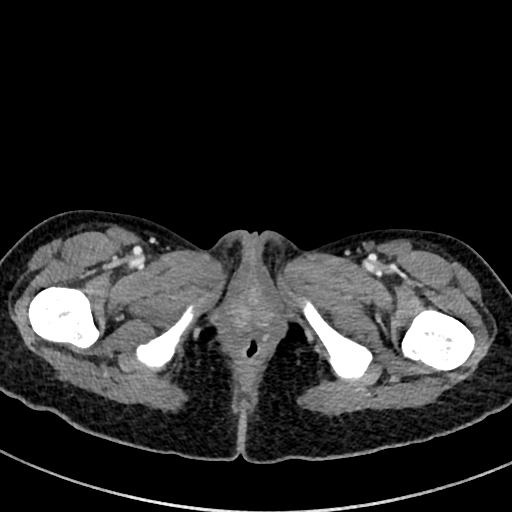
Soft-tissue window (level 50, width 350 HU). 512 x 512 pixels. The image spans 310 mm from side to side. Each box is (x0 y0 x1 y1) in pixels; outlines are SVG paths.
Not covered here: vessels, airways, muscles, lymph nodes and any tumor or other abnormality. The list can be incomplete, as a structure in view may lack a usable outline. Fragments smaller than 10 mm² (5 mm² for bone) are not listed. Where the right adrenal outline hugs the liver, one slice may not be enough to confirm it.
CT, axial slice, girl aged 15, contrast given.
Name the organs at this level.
Right proximal femur, rectum and left proximal femur.
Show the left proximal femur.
Outline M426 311L438 312L453 318L463 324L472 334L474 346L459 366L443 370L428 365L420 359H413L404 355L401 346L404 336L414 319Z.
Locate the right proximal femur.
Outline M52 287L75 289L86 297L93 325L98 331L97 337L91 344L80 346L69 341L46 339L35 332L29 317L30 304L40 292Z.
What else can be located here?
- Rectum: outline M250 334L258 336L264 343L263 350L260 356L254 363L250 365L246 363L241 356L242 342Z
- Other bones: outline M190 307V313L192 315L191 319L179 335L170 358L160 366H149L141 361L137 355L138 347L147 344L165 333L181 319Z; outline M308 302L333 330L343 337L364 347L371 354V359L367 367L359 377L346 378L336 372L330 362V354L327 348L305 315L304 309Z
- Skin surface: outline M74 210L137 216L201 246L212 244L235 230L272 231L303 247H316L353 234L391 228L427 230L452 236L472 248L510 288V407L442 437L367 455L325 461H203L136 449L80 431L56 416L29 407L0 391L1 255L40 222Z